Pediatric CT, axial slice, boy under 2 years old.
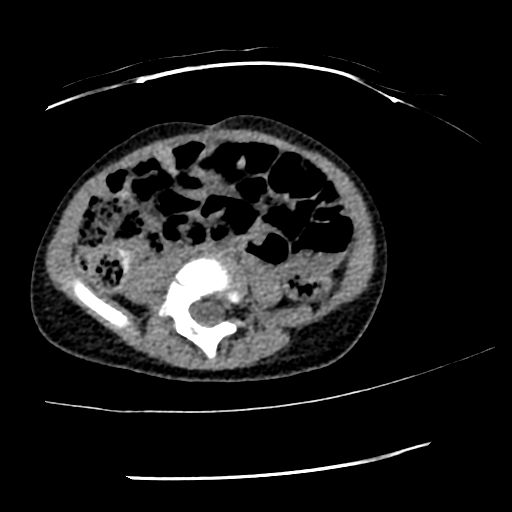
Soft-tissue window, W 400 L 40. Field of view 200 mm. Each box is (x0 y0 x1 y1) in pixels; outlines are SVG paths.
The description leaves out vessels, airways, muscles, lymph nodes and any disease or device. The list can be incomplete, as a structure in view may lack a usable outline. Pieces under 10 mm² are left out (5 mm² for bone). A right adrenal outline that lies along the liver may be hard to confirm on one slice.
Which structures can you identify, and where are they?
Small bowel: outline M195 138L258 139L304 153L333 180L355 221V239L341 265L330 273L291 271L267 275L223 246L132 263L128 262L119 245L76 248V231L84 205L107 173L137 158Z; area 43.2 cm²
Large bowel: (74 246 126 292); (281 273 333 303); area 4.8 cm²
Bone: outline M76 282L82 284L104 303L119 311L125 316L127 322L121 326L116 325L84 303L75 292L74 287Z; outline M204 257L215 258L229 270L230 288L212 291L193 301L187 309L189 315L196 323L204 327H213L222 322L232 323L236 327L235 331L220 339L213 357H209L197 344L179 333L171 315L160 314L171 284L179 283L176 277L178 272L192 260Z; (227 291 240 302)
Body surface (skin): outline M238 116L267 118L306 134L340 157L367 187L383 224L387 267L375 312L353 346L335 361L311 371L261 381L206 383L166 379L94 363L75 357L49 341L32 311V270L46 227L72 185L105 154L141 130L170 122L202 125Z